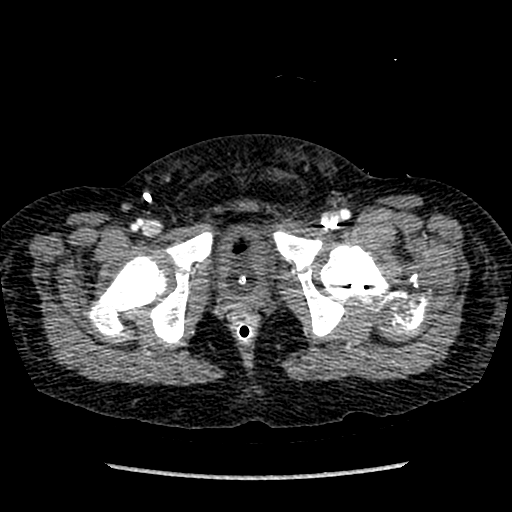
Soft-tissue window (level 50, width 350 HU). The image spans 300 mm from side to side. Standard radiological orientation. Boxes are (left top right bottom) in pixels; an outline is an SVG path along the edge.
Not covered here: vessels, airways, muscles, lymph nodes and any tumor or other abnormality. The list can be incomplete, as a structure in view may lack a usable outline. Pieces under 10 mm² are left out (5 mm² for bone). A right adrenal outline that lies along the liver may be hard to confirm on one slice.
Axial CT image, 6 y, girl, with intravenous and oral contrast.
Anatomy:
Right proximal femur at outline M137 256H144L157 265L163 275L165 289L154 300L117 313L116 317L121 328L117 333L107 335L96 326L92 318L91 308L104 295L126 265Z. Urinary bladder: (225 259 262 299). Rectum: (229 318 260 347). Left femoral head at outline M342 244H354L366 250L392 288L420 291L425 294V309L416 328L399 329L387 323L379 313L381 302L379 298L339 299L328 291L322 281L321 271L331 253Z. Other bones: outline M176 274L188 275V293L183 316V334L177 341L171 343L164 340L156 333L150 314L152 310L176 288Z; outline M204 232L209 233L211 236L210 249L208 254L201 261H193L190 264L188 271L181 269L167 250L169 248L190 240Z; outline M279 231L299 238L307 240H319L321 242V247L308 266H304L298 271L296 269L295 262L283 256L278 249L275 239V234Z; outline M309 269L311 270V282L318 292L327 297L331 295L336 302L342 305L344 309L339 321L325 335H317L312 330L313 328L310 309L303 292L302 283L298 277L300 273H305Z. Skin surface: outline M250 133L277 134L313 142L376 176H417L443 182L473 199L510 235V298L491 355L472 386L448 399L391 417L356 413L333 423L310 427L246 423L225 429H179L98 415L58 401L36 385L19 352L1 298V225L27 204L52 192L78 186H114L156 159L190 144Z.